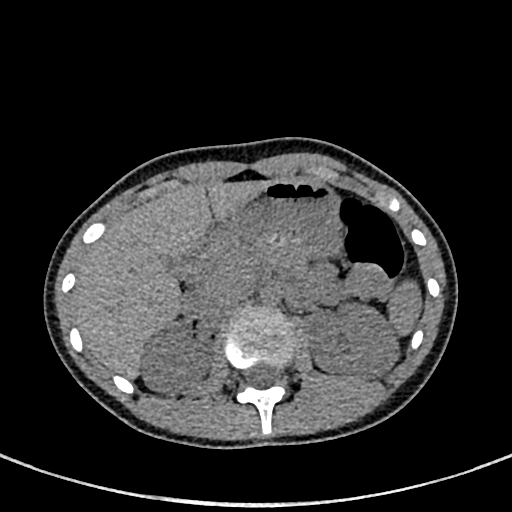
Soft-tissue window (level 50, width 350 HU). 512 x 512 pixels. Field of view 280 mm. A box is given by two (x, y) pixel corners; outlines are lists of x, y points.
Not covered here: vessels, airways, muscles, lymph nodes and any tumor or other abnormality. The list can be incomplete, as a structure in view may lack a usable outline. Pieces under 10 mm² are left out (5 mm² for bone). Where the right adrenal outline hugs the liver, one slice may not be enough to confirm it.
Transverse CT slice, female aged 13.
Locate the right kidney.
Outline (178, 318) (191, 320) (194, 337) (212, 348) (211, 367) (206, 376) (188, 390) (170, 393) (154, 391) (146, 386) (142, 375) (142, 348) (153, 332).
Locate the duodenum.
At (174, 250)-(211, 317).
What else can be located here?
- Spinal canal: (246, 365)-(281, 389)
- Liver: outline (260, 180) (262, 182) (258, 186) (206, 224) (172, 257) (179, 309) (143, 339) (137, 355) (136, 378) (123, 377) (106, 368) (86, 343) (74, 307) (76, 283) (94, 246) (126, 214) (172, 190) (207, 182)
- Spleen: (387, 278)-(421, 335)
- Stomach: outline (296, 175) (320, 180) (339, 195) (335, 208) (339, 234) (336, 257) (321, 261) (297, 260) (241, 242) (228, 243) (210, 257) (197, 257) (186, 250) (193, 238) (267, 181)
- Pancreas: (214, 245)-(255, 269)
- Small intestine: outline (252, 249) (262, 250) (298, 263) (332, 263) (342, 270) (354, 266) (373, 266) (380, 271) (381, 281) (377, 294) (372, 298) (346, 298) (333, 304) (317, 303) (311, 300) (299, 285) (284, 281) (274, 275) (256, 257)
- Large intestine: outline (346, 196) (364, 200) (381, 208) (391, 217) (401, 233) (407, 256) (405, 275) (392, 288) (385, 301) (381, 301) (378, 297) (385, 278) (384, 272) (370, 263) (348, 263) (344, 259) (339, 205) (341, 199)
- Left kidney: outline (343, 302) (363, 304) (380, 312) (401, 345) (398, 360) (380, 377) (369, 379) (357, 374) (327, 372) (312, 356) (305, 316) (331, 311)
- Skeleton: (62, 274)-(74, 291); (70, 328)-(82, 350); (83, 224)-(103, 242); (114, 376)-(132, 393); outline (229, 340) (240, 350) (242, 353) (242, 358) (246, 359) (254, 357) (256, 359) (247, 367) (236, 367) (229, 360) (226, 353) (226, 347) (230, 342); outline (275, 386) (281, 387) (284, 390) (284, 392) (281, 398) (273, 405) (271, 410) (271, 430) (268, 433) (264, 433) (262, 430) (260, 412) (257, 406) (254, 403) (248, 401) (242, 403) (238, 400) (237, 396) (239, 393) (243, 392) (249, 387) (257, 390) (266, 390); (390, 199)-(398, 210); (412, 230)-(425, 245); (412, 331)-(422, 347); (428, 279)-(439, 296)
- Outer skin contour: outline (279, 137) (322, 140) (361, 156) (403, 185) (430, 214) (449, 246) (457, 277) (457, 307) (445, 350) (426, 383) (404, 407) (372, 427) (340, 438) (298, 445) (207, 449) (142, 433) (95, 401) (76, 382) (58, 356) (48, 333) (43, 309) (44, 283) (52, 254) (71, 223) (112, 184) (140, 164) (186, 148)